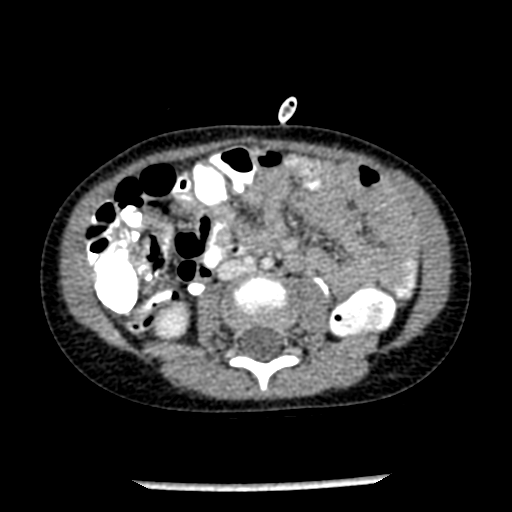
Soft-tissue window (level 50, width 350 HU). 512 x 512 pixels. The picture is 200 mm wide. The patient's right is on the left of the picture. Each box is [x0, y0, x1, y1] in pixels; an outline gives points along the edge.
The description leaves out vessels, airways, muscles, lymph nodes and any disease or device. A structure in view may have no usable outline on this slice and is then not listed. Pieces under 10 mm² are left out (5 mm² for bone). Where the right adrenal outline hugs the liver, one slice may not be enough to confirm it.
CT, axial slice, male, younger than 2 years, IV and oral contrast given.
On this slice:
Small intestine: outline 252,144 333,161 363,162 379,169 396,184 417,220 420,257 404,262 392,291 382,285 364,284 337,298 321,277 291,271 280,262 284,255 281,251 264,249 225,259 207,282 152,285 144,279 141,274 144,213 137,206 110,196 118,178 138,172 149,162 166,160 180,172 191,173 192,190 200,203 205,206 226,204 243,194 256,179 258,165; [123, 308, 159, 334]; about 45.7 cm² on this slice. The large intestine is at outline 106,200 130,204 140,210 143,215 140,275 151,286 177,288 183,296 182,301 153,307 132,318 116,317 100,305 83,240 92,213; outline 242,144 252,151 257,169 255,178 243,192 229,201 214,205 201,202 194,192 192,166 211,152; outline 412,260 418,265 415,287 408,299 397,302 395,317 387,329 380,333 356,333 344,336 335,336 330,332 330,312 340,300 358,288 368,285 379,286 390,293 393,292 404,265; about 19.8 cm² on this slice. Right kidney at [154, 302, 189, 339]; about 1.6 cm² on this slice. Skeleton at outline 284,355 295,356 298,361 293,365 285,366 273,372 269,376 266,388 264,390 260,387 260,382 257,376 252,371 244,367 233,366 230,364 230,360 238,356 244,356 256,362 266,364; [235, 278, 285, 311]. The outer skin contour is at outline 279,123 336,130 384,148 420,170 448,200 467,242 471,289 461,330 445,358 419,382 389,397 353,405 275,411 207,413 163,409 131,401 91,381 59,347 42,306 42,249 50,224 64,200 102,164 147,138 201,126.